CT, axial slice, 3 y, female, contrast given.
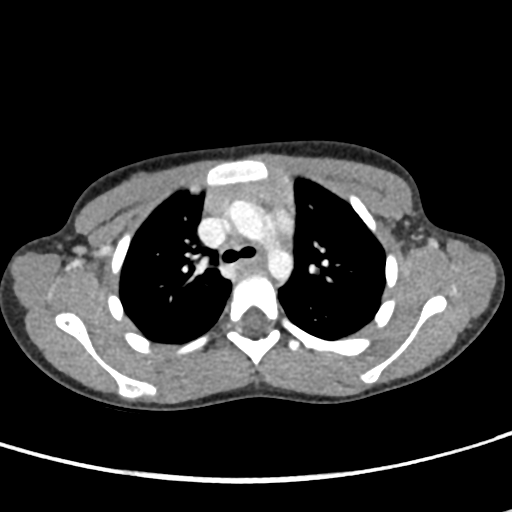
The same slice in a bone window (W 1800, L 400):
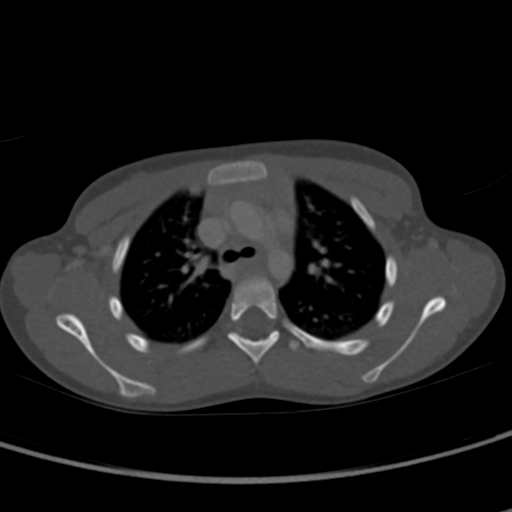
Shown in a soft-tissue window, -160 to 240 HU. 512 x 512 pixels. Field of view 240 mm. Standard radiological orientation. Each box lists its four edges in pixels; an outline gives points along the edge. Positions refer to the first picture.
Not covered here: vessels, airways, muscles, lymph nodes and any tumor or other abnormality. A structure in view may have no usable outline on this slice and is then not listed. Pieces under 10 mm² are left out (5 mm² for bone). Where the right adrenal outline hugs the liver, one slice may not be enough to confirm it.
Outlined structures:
Right lung at outline (178, 192) (202, 198) (196, 239) (193, 242) (185, 240) (193, 250) (200, 250) (188, 250) (183, 255) (186, 261) (180, 270) (183, 274) (189, 273) (185, 282) (190, 283) (208, 268) (214, 268) (229, 281) (230, 291) (219, 316) (206, 331) (187, 341) (170, 343) (149, 338) (127, 314) (120, 297) (120, 279) (136, 232) (161, 204). Left lung at outline (299, 178) (316, 182) (345, 200) (385, 252) (385, 286) (377, 311) (362, 328) (339, 339) (322, 339) (301, 329) (290, 321) (278, 299) (278, 289) (294, 266) (294, 184). Thymus at left=203, top=179, right=293, bottom=216. The esophagus is at left=246, top=254, right=266, bottom=268. Bone at outline (63, 313) (72, 313) (79, 318) (86, 330) (94, 351) (104, 363) (128, 378) (151, 385) (155, 388) (155, 392) (153, 394) (142, 393) (134, 397) (122, 395) (119, 392) (118, 383) (114, 377) (92, 356) (78, 339) (64, 331) (56, 324) (55, 318); left=108, top=296, right=122, bottom=320; left=112, top=235, right=129, bottom=272; left=125, top=333, right=148, bottom=353; left=179, top=338, right=205, bottom=352; left=207, top=161, right=267, bottom=184; outline (273, 330) (277, 330) (279, 332) (279, 337) (277, 341) (264, 353) (257, 363) (255, 363) (244, 351) (227, 336) (230, 332) (236, 332) (244, 338) (257, 341) (266, 338); left=230, top=276, right=277, bottom=321; outline (284, 321) (287, 321) (311, 336) (328, 342) (335, 342) (347, 339) (366, 339) (368, 341) (368, 344) (362, 351) (355, 355) (344, 355) (331, 350) (318, 350) (312, 347) (307, 347) (284, 325); left=290, top=341, right=297, bottom=349; left=350, top=196, right=375, bottom=229; outline (439, 295) (445, 299) (445, 307) (440, 312) (436, 312) (429, 316) (421, 324) (412, 340) (380, 372) (378, 377) (374, 381) (365, 382) (361, 378) (362, 375) (384, 362) (399, 349) (415, 328) (420, 318) (421, 312) (427, 301); left=375, top=300, right=394, bottom=326; left=386, top=256, right=397, bottom=286. Body surface (skin): outline (289, 140) (346, 142) (389, 157) (409, 174) (426, 212) (436, 223) (481, 242) (495, 255) (505, 280) (499, 305) (479, 335) (449, 363) (415, 382) (347, 403) (247, 398) (194, 409) (139, 413) (100, 405) (58, 383) (25, 354) (1, 323) (1, 268) (24, 245) (58, 228) (82, 193) (102, 176) (128, 164) (168, 153).